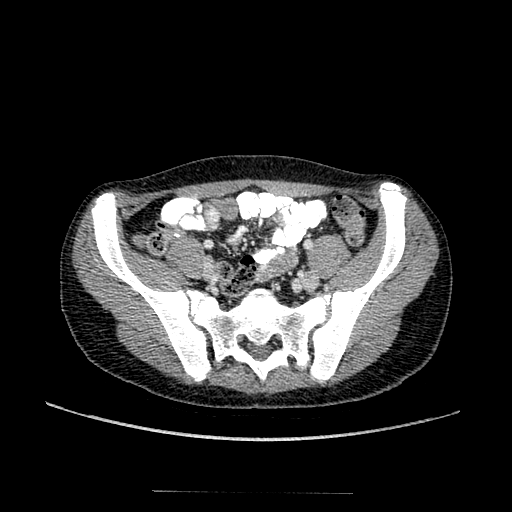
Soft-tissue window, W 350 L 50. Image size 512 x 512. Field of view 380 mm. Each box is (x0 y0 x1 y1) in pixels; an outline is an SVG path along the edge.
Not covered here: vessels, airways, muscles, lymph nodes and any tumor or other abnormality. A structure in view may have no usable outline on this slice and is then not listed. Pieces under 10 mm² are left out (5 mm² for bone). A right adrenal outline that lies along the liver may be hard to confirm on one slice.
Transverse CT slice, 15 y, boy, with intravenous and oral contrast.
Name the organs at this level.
Large intestine and small intestine.
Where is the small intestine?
Outline M247 189L299 201L320 198L326 203L327 214L298 243L299 259L294 268L259 281L242 294L230 297L222 294L213 281L214 263L225 261L236 266L239 256L268 244L275 227L270 216L245 220L247 230L233 244H229L226 237L239 224L229 219H221L215 232L168 233L154 222L160 217L161 206L172 197L210 199L234 196Z.
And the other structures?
- Large intestine: (131 232 168 257); (330 193 365 247)
- Bones: outline M386 182L397 185L406 198L404 250L397 265L374 288L360 310L335 370L326 379L315 377L311 367L315 358L314 332L331 317L330 302L325 306V319L307 334L308 359L305 364L299 365L296 358L288 354L287 364L272 368L263 379L246 362L230 354L217 360L210 333L188 312L190 321L205 338L209 363L205 377L197 381L185 370L153 308L110 269L95 238L92 209L101 195L112 194L122 257L145 286L157 291H197L214 298L225 312L238 306L252 291L263 289L282 306L295 308L316 297L332 296L336 291H353L370 280L385 245V212L380 187Z with a hole M273 333L278 335L284 346L264 361L253 359L238 347L235 339L237 335L244 334L251 341L263 343Z
- Skin surface: outline M231 155L288 156L358 174L394 176L407 183L425 201L447 239L452 288L439 344L417 373L395 389L364 401L318 408L233 410L197 407L163 399L111 376L86 357L70 332L60 303L62 244L84 199L108 182L133 180L195 160Z